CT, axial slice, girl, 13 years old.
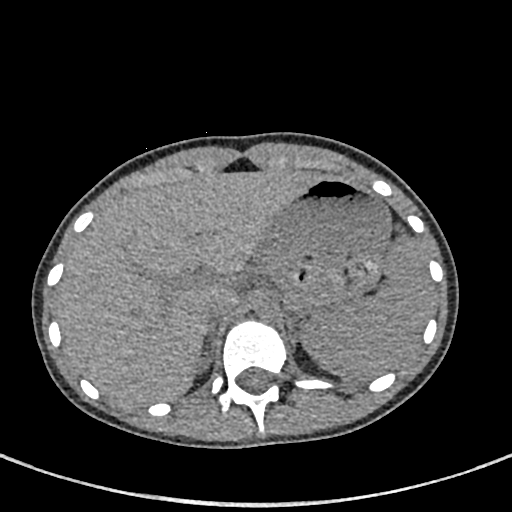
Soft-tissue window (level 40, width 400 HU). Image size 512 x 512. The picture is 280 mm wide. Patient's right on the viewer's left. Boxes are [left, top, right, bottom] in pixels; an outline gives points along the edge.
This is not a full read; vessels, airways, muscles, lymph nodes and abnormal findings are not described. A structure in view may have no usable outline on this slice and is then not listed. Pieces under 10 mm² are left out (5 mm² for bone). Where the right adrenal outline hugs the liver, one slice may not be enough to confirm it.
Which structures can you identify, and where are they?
The spinal canal is at [236, 367, 276, 394]. The liver is at outline 304,170 317,173 285,200 241,261 237,269 235,296 211,318 197,355 193,381 186,391 170,400 128,401 106,395 84,377 64,340 60,303 70,260 88,228 103,211 134,190 157,182 260,171; 103.2 cm². The spleen is at outline 397,222 417,238 423,249 433,283 435,308 416,351 404,365 364,382 350,381 328,371 307,354 300,341 299,327 315,316 355,310 376,294 385,280 385,262; 32.7 cm². Stomach: outline 322,174 352,180 377,194 389,209 391,234 379,279 364,299 348,308 297,319 288,313 277,286 255,267 250,257 291,196; 42.6 cm². Right adrenal gland at [205, 315, 221, 350]. Left adrenal gland: [286, 319, 295, 350]. Right kidney: [198, 350, 211, 374]. Bones at [48, 264, 62, 285]; [49, 322, 60, 346]; [74, 212, 92, 231]; [80, 380, 98, 398]; [149, 403, 169, 415]; [212, 377, 222, 393]; outline 248,321 273,329 285,351 285,359 278,372 250,365 234,378 234,383 251,395 258,396 273,386 277,387 278,398 275,401 268,401 264,407 262,431 248,405 236,403 231,397 224,411 220,401 220,397 228,390 228,377 224,367 226,339 233,328; [296, 380, 330, 388]; [370, 374, 394, 391]; [373, 181, 391, 195]; [408, 216, 423, 232]; [423, 320, 436, 343]; [429, 261, 442, 281]. Skin surface at outline 270,132 312,134 362,150 397,174 431,212 449,246 458,286 455,327 438,367 413,395 383,417 349,433 315,441 237,449 184,447 128,433 83,412 51,378 40,353 32,321 32,288 36,271 65,215 104,176 144,152 191,138.